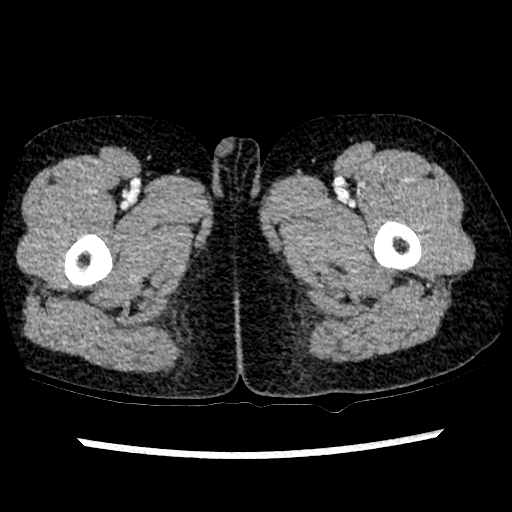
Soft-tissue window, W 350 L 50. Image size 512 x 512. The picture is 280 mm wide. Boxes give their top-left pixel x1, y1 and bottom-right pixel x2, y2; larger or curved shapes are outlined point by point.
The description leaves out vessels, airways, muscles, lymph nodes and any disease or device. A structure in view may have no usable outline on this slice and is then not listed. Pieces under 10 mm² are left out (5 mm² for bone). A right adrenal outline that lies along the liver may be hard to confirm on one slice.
Transverse CT slice, 9 y, boy, with intravenous contrast.
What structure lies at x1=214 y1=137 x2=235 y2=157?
Gonad (testis).
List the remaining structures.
- Bones: x1=64 y1=234 x2=112 y2=285; x1=373 y1=221 x2=421 y2=268
- Skin surface: outline [364, 113, 409, 116, 447, 134, 474, 162, 510, 222, 510, 298, 495, 338, 470, 362, 441, 377, 383, 393, 275, 399, 238, 388, 220, 397, 192, 401, 145, 399, 85, 389, 44, 377, 26, 364, 1, 299, 1, 212, 22, 153, 36, 135, 57, 124, 80, 118, 134, 115, 177, 124, 206, 145, 214, 145, 222, 137, 232, 134, 268, 147, 309, 120]